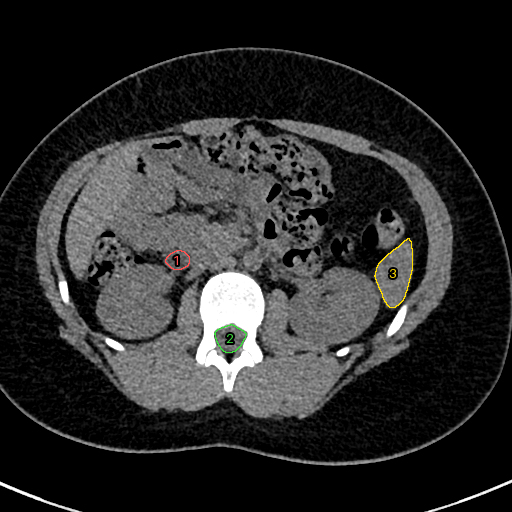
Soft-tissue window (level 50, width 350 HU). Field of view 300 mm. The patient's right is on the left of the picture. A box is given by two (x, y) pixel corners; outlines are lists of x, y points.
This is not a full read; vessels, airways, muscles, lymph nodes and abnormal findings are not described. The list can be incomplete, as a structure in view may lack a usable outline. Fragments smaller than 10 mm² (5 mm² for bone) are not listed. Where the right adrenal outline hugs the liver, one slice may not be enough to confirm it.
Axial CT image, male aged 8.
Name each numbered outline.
1: duodenum
2: vertebral canal
3: spleen
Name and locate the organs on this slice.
| Label | Position |
|---|---|
| Vertebral canal | (214, 324)-(246, 352) |
| Liver | outline (131, 143) (136, 147) (129, 179) (121, 197) (99, 229) (87, 265) (78, 276) (70, 266) (67, 253) (68, 218) (93, 172) (112, 153) |
| Spleen | (374, 238)-(412, 307) |
| Pancreas | (201, 223)-(240, 253) |
| Duodenum | (165, 250)-(189, 269) |
| Small bowel | outline (178, 135) (190, 140) (211, 166) (249, 177) (270, 173) (280, 182) (282, 192) (272, 214) (289, 243) (277, 256) (267, 252) (256, 239) (246, 207) (225, 201) (192, 203) (177, 192) (174, 205) (165, 213) (186, 211) (203, 214) (207, 222) (199, 231) (201, 247) (149, 253) (129, 244) (106, 225) (134, 173) (139, 142) |
| Large bowel | outline (107, 228) (115, 232) (125, 244) (144, 256) (147, 260) (128, 265) (111, 275) (99, 287) (93, 287) (86, 281) (86, 272) (98, 236); outline (246, 124) (252, 124) (265, 136) (281, 132) (293, 134) (316, 148) (331, 166) (335, 194) (325, 205) (330, 218) (324, 231) (344, 232) (351, 237) (355, 248) (345, 257) (326, 261) (314, 277) (293, 273) (280, 260) (291, 243) (277, 221) (277, 208) (285, 192) (281, 177) (268, 169) (251, 174) (206, 159) (200, 139) (203, 135) (238, 129); (360, 203)-(405, 251) |
| Right kidney | outline (145, 263) (158, 264) (169, 273) (171, 287) (166, 295) (173, 308) (171, 319) (161, 332) (151, 337) (129, 339) (115, 335) (105, 329) (97, 318) (95, 310) (98, 296) (113, 277) |
| Left kidney | outline (332, 267) (346, 267) (367, 276) (377, 290) (379, 306) (372, 322) (359, 335) (344, 343) (328, 345) (296, 334) (290, 325) (288, 306) (292, 296) (314, 292) (320, 288) (327, 271) |
| Bone | (60, 281)-(67, 301); (106, 338)-(123, 350); outline (226, 272) (242, 274) (253, 280) (263, 298) (263, 316) (255, 332) (255, 343) (261, 352) (261, 360) (252, 366) (240, 368) (229, 391) (224, 389) (221, 372) (215, 365) (207, 366) (196, 359) (204, 333) (200, 313) (203, 289) (210, 279) with a hole (231, 322) (244, 329) (248, 335) (240, 356) (228, 364) (213, 349) (213, 333) (218, 327); (337, 348)-(348, 355); (388, 306)-(405, 335) |
| Body surface (skin) | outline (247, 46) (294, 50) (334, 60) (395, 89) (428, 114) (455, 142) (491, 200) (510, 249) (510, 355) (480, 407) (454, 431) (417, 451) (355, 465) (299, 463) (228, 447) (164, 453) (120, 452) (85, 445) (58, 435) (30, 419) (1, 395) (1, 188) (53, 128) (85, 101) (119, 79) (176, 56) |